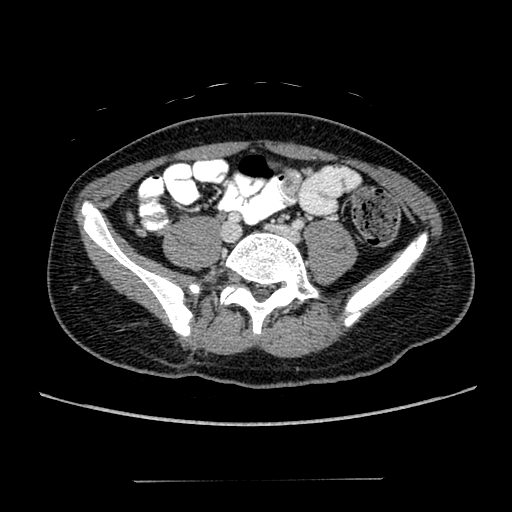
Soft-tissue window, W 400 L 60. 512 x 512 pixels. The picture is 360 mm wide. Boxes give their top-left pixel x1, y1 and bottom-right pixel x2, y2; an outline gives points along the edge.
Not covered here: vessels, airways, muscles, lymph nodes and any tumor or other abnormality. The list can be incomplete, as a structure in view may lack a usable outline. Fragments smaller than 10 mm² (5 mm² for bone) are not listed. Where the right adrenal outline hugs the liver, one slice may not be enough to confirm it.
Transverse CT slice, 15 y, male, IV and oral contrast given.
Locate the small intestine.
Outline [208, 159, 225, 160, 232, 173, 261, 181, 281, 168, 293, 168, 305, 175, 330, 164, 355, 170, 361, 181, 337, 200, 337, 210, 332, 214, 311, 215, 299, 204, 293, 204, 248, 224, 240, 211, 225, 211, 217, 207, 225, 189, 223, 184, 194, 178, 199, 197, 185, 205, 164, 189, 158, 200, 167, 212, 168, 224, 155, 232, 144, 229, 138, 212, 140, 182, 149, 175, 161, 174, 171, 164, 189, 165].
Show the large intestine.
At x1=236 y1=152 x2=274 y2=178; x1=351 y1=185 x2=400 y2=247.
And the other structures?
- Skeleton: outline [85, 202, 91, 204, 99, 212, 116, 245, 127, 258, 141, 268, 165, 278, 181, 289, 183, 293, 182, 302, 192, 315, 188, 322, 190, 332, 187, 335, 184, 336, 173, 328, 165, 310, 146, 283, 89, 236, 84, 229, 86, 217, 81, 212]; x1=189 y1=284 x2=199 y2=293; outline [255, 233, 278, 235, 292, 243, 301, 257, 308, 282, 317, 292, 316, 297, 301, 300, 296, 296, 289, 303, 274, 307, 264, 317, 259, 333, 253, 331, 251, 314, 242, 305, 220, 301, 221, 293, 228, 286, 234, 291, 243, 288, 261, 303, 287, 285, 284, 280, 266, 284, 248, 280, 226, 265, 226, 260, 234, 248, 244, 238]; outline [423, 234, 426, 236, 426, 241, 419, 256, 411, 263, 402, 275, 374, 300, 359, 309, 358, 311, 360, 314, 357, 318, 347, 325, 345, 319, 352, 312, 348, 311, 346, 307, 352, 296, 384, 272, 412, 243, 414, 243]
- Outer skin contour: outline [236, 112, 293, 112, 333, 120, 377, 138, 425, 171, 453, 206, 473, 261, 473, 295, 461, 320, 442, 337, 411, 349, 391, 366, 372, 375, 281, 389, 253, 389, 201, 377, 144, 375, 110, 365, 78, 346, 54, 315, 46, 281, 54, 225, 71, 185, 106, 156, 153, 131, 191, 118]